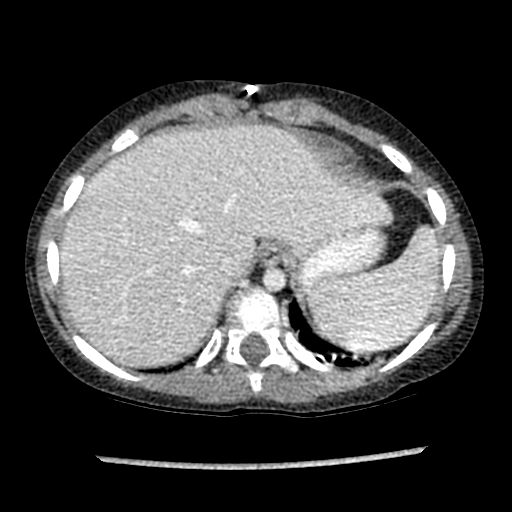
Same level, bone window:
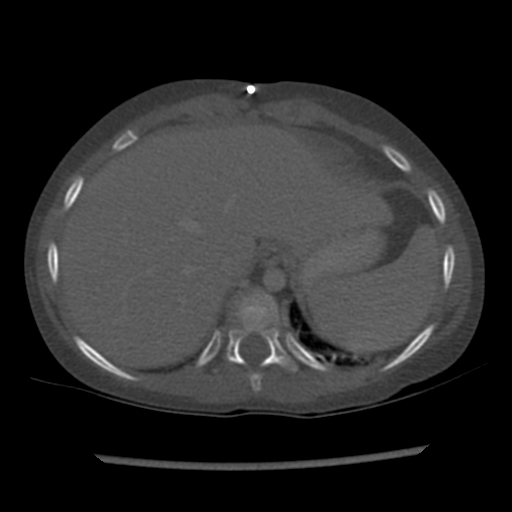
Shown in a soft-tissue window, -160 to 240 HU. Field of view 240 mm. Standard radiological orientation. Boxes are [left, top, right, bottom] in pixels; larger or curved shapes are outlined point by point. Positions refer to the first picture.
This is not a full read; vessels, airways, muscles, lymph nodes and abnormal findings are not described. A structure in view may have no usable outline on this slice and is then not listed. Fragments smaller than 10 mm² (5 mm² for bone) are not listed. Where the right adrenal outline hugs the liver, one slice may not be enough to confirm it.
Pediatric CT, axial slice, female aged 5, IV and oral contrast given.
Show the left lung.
Outline 295,309 299,309 313,332 324,342 322,348 314,349 307,347 300,340 298,332 292,327 290,323 290,314; about 1.5 cm² on this slice.
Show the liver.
Outline 238,122 265,122 283,128 327,167 377,193 387,204 392,222 382,228 356,230 306,251 296,251 276,239 259,238 247,268 223,298 211,330 194,351 159,367 119,365 79,334 64,301 60,254 70,213 93,175 116,154 168,130; about 105.3 cm² on this slice.
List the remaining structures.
Spinal canal: [241, 336, 267, 361]
Esophagus: [257, 242, 288, 266]; about 1.3 cm² on this slice
Stomach: outline 363,230 380,231 388,238 384,249 374,262 339,277 308,284 300,280 298,266 300,260 306,254; about 6.5 cm² on this slice
Spleen: outline 425,224 433,229 436,239 437,286 417,328 404,342 379,350 345,348 324,336 310,312 309,289 387,262 405,247 414,231; about 21.6 cm² on this slice
Skeleton: [47, 242, 58, 282]; [62, 176, 84, 211]; outline 75,337 82,339 110,363 137,379 129,380 120,377 94,363 89,358 86,357 80,350 74,339; [112, 129, 137, 151]; [198, 330, 221, 365]; outline 259,290 267,294 277,307 278,319 275,325 279,331 277,339 296,364 297,370 295,372 278,363 262,365 262,361 270,354 270,349 266,339 253,330 245,335 239,344 239,354 245,362 243,364 232,362 226,357 230,340 229,331 231,329 242,330 244,328 244,324 236,315 238,306 245,297 248,298 255,293 260,293; [248, 373, 261, 390]; outline 288,332 301,346 310,352 320,364 327,368 323,371 319,370 299,360 286,345 286,333; [382, 146, 410, 171]; outline 429,325 433,325 434,327 427,340 418,350 397,365 383,370 383,368 386,365 397,357 409,345 411,341; [427, 189, 446, 223]; [442, 245, 455, 288]
Outer skin contour: outline 186,80 300,82 335,88 364,98 387,111 429,149 452,178 467,205 483,260 484,284 479,318 467,345 452,363 373,405 303,415 250,411 198,415 130,403 84,383 59,362 38,327 26,285 26,238 36,204 62,159 104,116 148,90